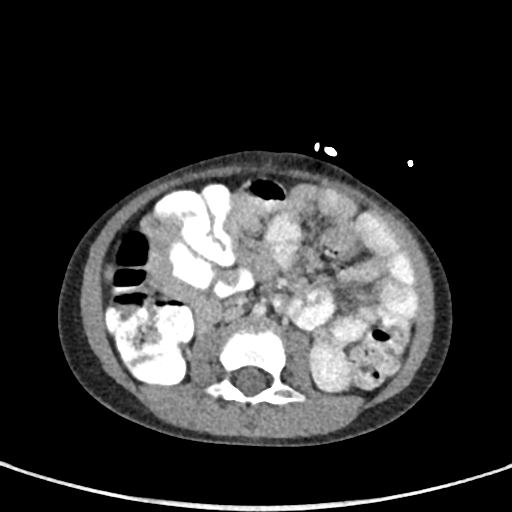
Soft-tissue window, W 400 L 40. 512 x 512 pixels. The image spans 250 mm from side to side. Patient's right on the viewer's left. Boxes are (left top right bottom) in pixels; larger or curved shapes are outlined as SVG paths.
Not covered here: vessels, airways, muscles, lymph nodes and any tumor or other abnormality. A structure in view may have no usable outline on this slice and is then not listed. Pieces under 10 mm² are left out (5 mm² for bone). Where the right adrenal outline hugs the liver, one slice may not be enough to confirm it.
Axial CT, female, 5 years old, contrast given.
Anatomy:
Large intestine at outline M128 230L142 231L151 240L148 274L151 291L157 296L184 301L193 315V336L181 346L186 372L177 383L158 384L136 379L122 361L114 338L106 329L105 309L111 288L102 277V268L112 258V248L117 239Z; outline M389 313L402 315L411 325L400 367L395 373L387 377L377 389L369 391L359 388L352 383V369L348 356Z. Small intestine: outline M254 174L269 176L288 187L313 183L335 188L372 210L394 234L413 269L419 294V307L413 321L402 313L389 311L359 340L347 343L343 348L317 345L312 342L310 332L275 309L260 292L262 283L259 281L249 290L223 299L220 321L210 331L197 332L196 316L185 299L161 295L153 290L150 275L154 242L139 227V220L168 192L186 189L199 192L211 183H223L233 192Z. Left kidney: (310 346 351 392). Bones at outline M243 332L250 334L271 332L280 340L284 362L279 372V380L303 395L304 398L301 401L253 403L227 399L220 394L210 392L209 389L212 386L227 381L244 396L254 397L273 384L274 377L257 365H243L234 369L224 366L220 357L226 344L233 336Z. Skin surface at outline M253 149L307 155L342 167L404 212L425 235L441 261L452 307L447 355L437 377L421 398L399 417L373 431L310 447L242 446L183 439L142 426L110 410L81 385L68 365L58 330V302L72 254L93 223L125 195L163 174L213 156Z.